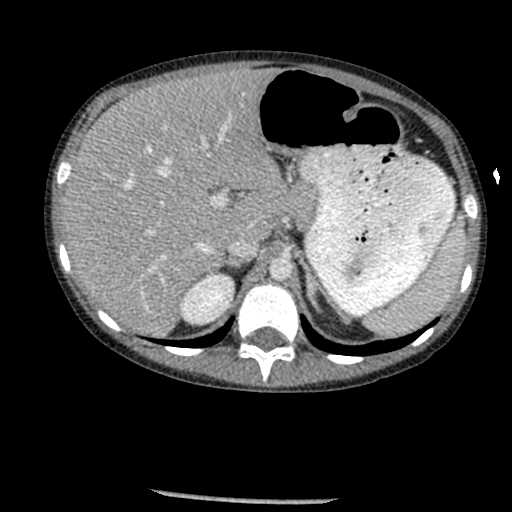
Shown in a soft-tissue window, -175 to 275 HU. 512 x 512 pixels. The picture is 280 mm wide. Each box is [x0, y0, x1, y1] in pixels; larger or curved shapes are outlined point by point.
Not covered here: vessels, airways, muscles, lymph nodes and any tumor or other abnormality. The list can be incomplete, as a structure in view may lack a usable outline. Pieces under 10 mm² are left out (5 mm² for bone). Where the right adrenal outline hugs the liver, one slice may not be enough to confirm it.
Axial CT image, female aged 8, with intravenous and oral contrast.
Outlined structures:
[{"structure": "liver", "location": ["outline 252,68 280,70 264,88 257,105 261,139 281,177 279,191 269,204 263,226 255,238 204,272 184,291 177,321 167,334 153,336 130,329 113,318 92,297 70,253 65,202 76,154 98,117 130,94 167,82"]},
{"structure": "right lung", "location": ["outline 226,324 228,324 229,327 225,334 218,341 211,345 206,345 203,347 182,347 175,343 183,340 194,340 196,338 207,336 219,330"]},
{"structure": "right kidney", "location": ["[181, 273, 234, 325]"]},
{"structure": "spinal canal", "location": ["[252, 327, 281, 350]"]},
{"structure": "stomach", "location": ["outline 291,69 317,72 348,82 358,89 363,101 378,104 392,112 401,123 403,146 434,162 452,185 453,215 425,268 402,293 357,316 346,312 333,300 303,247 304,236 316,216 320,191 297,176 294,162 288,155 275,151 269,145 260,123 259,106 264,92 278,74"]},
{"structure": "pancreas", "location": ["[270, 187, 316, 219]"]},
{"structure": "left adrenal gland", "location": ["outline 299,253 304,257 324,289 328,298 337,308 334,308 330,305 319,289 317,291 317,297 321,306 321,312 318,312 314,308 306,292 304,272 302,266 297,259"]},
{"structure": "left lung", "location": ["outline 304,321 314,332 323,339 333,344 338,344 340,346 365,346 373,342 397,340 399,338 409,336 411,334 415,334 416,337 408,343 396,349 381,351 379,353 370,353 367,355 347,355 344,353 333,353 331,351 321,349 316,346 308,338 304,330"]},
{"structure": "spleen", "location": ["outline 456,222 459,222 465,231 465,249 455,289 445,306 422,325 399,335 381,337 369,330 363,324 362,317 393,302 422,277 432,263 448,229"]},
{"structure": "bones", "location": ["[57, 162, 70, 183]", "[59, 245, 70, 271]", "[98, 311, 119, 330]", "[166, 347, 200, 356]", "[238, 286, 297, 339]", "outline 243,344 255,346 264,352 269,352 275,348 290,347 293,351 294,356 290,360 284,360 280,358 275,359 270,367 267,377 264,380 257,360 250,356 242,357 240,355 240,348", "[329, 355, 361, 364]", "[413, 328, 433, 345]", "[461, 266, 471, 291]", "[465, 195, 477, 218]"]},
{"structure": "skin surface", "location": ["outline 228,50 297,52 369,68 422,96 460,134 477,170 485,201 485,261 477,293 460,326 441,348 421,363 365,385 334,391 266,393 205,387 161,375 122,357 92,335 75,314 53,271 44,232 46,179 64,129 92,94 116,78 159,62"]}]